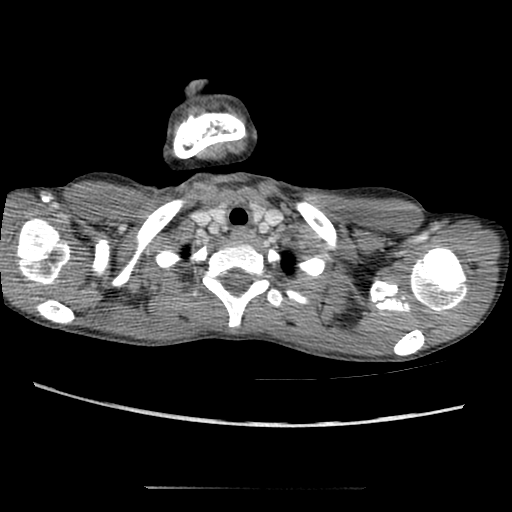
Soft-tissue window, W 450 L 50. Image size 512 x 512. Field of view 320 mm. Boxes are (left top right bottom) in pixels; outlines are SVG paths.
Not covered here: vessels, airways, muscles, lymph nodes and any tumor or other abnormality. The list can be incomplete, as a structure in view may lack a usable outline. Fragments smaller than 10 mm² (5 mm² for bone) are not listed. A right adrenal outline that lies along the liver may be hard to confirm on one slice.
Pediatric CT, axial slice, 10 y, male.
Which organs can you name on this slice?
Spinal canal, left lung and esophagus.
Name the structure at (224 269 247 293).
Spinal canal.
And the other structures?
Left lung: (282 256 292 267)
Esophagus: (231 226 254 240)
Skeleton: (17 219 69 284); (37 300 73 322); (93 240 109 273); outline M174 200H180L182 202L179 209L140 252L127 280L120 285H114L112 282L134 257L138 247V232L148 216L158 208Z; (156 251 179 267); (174 113 245 158); (192 246 207 260); outline M239 246H249L262 256L263 267L261 273H251L241 267L233 266L224 272H220L214 279L231 296L236 298H239L258 280H266L268 285L263 292L247 302L241 314L239 324L230 326V316L226 307L204 284L202 279L209 270L210 258L215 253L226 248H236Z; (268 249 279 261); (268 290 282 306); (287 290 306 303); outline M303 202L315 207L329 220L335 230L336 236L335 245L333 247H330L323 238L319 237L305 220L297 208L298 204Z; (299 257 324 276); outline M376 281L394 284L397 287V291L393 295H386L385 297L390 299L394 298L396 301L401 302L403 305L406 303L409 309L405 311L388 309L381 310L378 308L376 304L382 302L383 300L378 299L372 301L370 293V290Z; (394 329 424 355); outline M436 247L448 249L456 257L465 277L462 283L466 288L463 298L454 306L440 310L433 309L420 301L415 296L411 286L413 267L429 250Z
Outer skin contour: outline M195 88L232 96L244 106L256 133L255 145L244 163V167L253 173L316 188H389L412 197L435 212L472 214L497 223L510 237L511 264L499 297L488 315L460 340L420 359L362 363L321 357L250 339H201L159 346L117 343L45 327L12 309L1 296L0 282L1 213L9 196L21 188L59 186L95 172L120 174L153 186L176 182L180 174L164 156L166 130L174 109Z